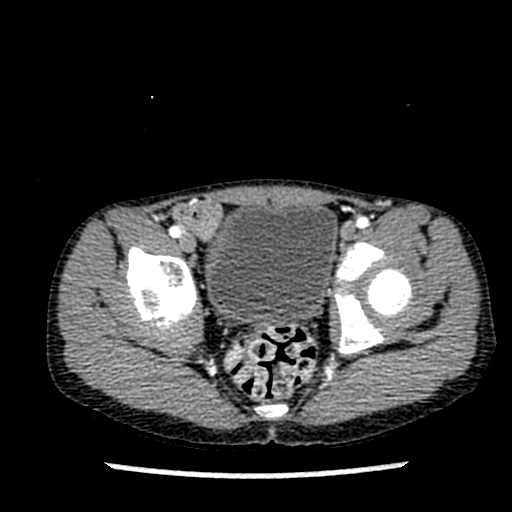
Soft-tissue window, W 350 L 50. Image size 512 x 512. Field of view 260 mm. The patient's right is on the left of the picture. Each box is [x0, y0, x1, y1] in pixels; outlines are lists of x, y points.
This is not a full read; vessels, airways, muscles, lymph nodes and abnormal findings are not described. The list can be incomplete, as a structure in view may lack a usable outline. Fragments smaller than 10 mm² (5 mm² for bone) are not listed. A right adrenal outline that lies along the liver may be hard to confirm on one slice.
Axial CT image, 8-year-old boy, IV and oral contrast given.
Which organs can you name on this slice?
Small intestine, urinary bladder, rectum and left femoral head.
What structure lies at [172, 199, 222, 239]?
Small intestine.
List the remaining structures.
- Urinary bladder: outline 306,204 325,206 337,217 332,266 320,312 303,319 253,321 231,320 218,314 208,298 206,262 210,246 229,215 243,208; 34.3 cm²
- Rectum: outline 278,321 292,322 311,332 317,350 316,364 307,381 292,395 272,402 255,401 242,391 228,367 226,341 233,332 242,328; 15.3 cm²
- Left femoral head: [370, 272, 409, 313]; 3.3 cm²
- Other bones: outline 133,248 151,255 171,256 185,264 195,291 195,302 189,312 166,323 162,318 142,318 127,279 128,255; [259, 404, 286, 416]; outline 349,295 353,296 357,300 365,317 379,332 382,339 368,347 350,353 345,353 340,349 342,326 336,297 345,297; outline 359,242 364,242 379,249 382,252 382,256 374,260 358,275 350,279 340,277 338,275 338,271 343,266 344,262 348,257 349,252
- Skin surface: outline 255,178 308,180 406,198 438,208 457,219 468,230 481,255 494,324 491,353 470,391 441,413 415,425 341,447 225,446 167,439 114,421 66,397 55,385 48,368 46,317 54,270 75,229 91,214 115,202 198,185